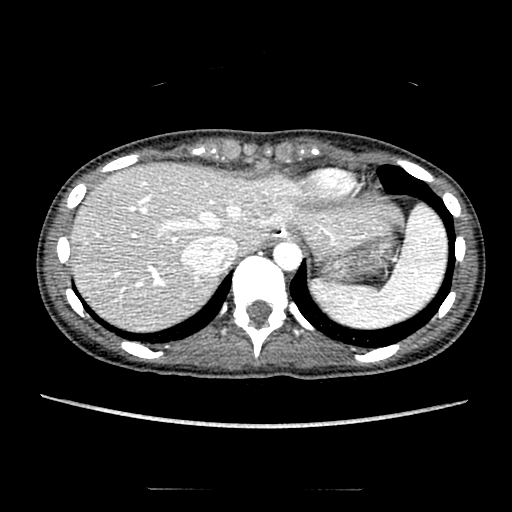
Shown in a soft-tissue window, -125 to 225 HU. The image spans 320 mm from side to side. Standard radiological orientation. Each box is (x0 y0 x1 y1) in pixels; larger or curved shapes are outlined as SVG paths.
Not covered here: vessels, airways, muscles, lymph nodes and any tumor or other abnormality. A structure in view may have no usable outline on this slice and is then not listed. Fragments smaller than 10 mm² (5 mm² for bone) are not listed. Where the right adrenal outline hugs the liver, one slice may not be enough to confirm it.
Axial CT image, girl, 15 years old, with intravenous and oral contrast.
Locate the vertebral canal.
At (246 300 272 322).
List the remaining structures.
- Liver: outline M154 162L192 163L241 178L281 174L301 182L313 202L322 207L368 198L386 200L400 209L405 226L385 235L362 239L344 251L319 258L311 252L306 238L290 224H274L267 230L262 244L236 259L208 299L189 316L155 331H128L97 314L79 292L71 260V232L82 202L106 178L122 169Z
- Right lung: outline M229 274L231 276L230 292L214 320L196 334L172 343H149L123 337L103 327L86 309L87 306L101 318L121 330L135 333L152 332L175 324L194 313L209 298L222 279Z
- Esophagus: (268 224 299 243)
- Left lung: outline M302 267L305 269V287L311 301L320 313L329 321L327 326L330 328L333 325H335L337 328L335 330L333 331L327 329L321 323L315 325L302 313L294 300L290 292V284Z; outline M451 261L449 289L435 312L422 325L396 341L380 345L372 342L370 338L371 333L385 330L410 320L418 315L432 302L444 283Z; outline M382 166H395L420 180L443 203L451 215V221L453 225V238L451 242L444 220L428 202L410 193H393L384 186L378 174V170Z
- Heart: (306 168 357 202)
- Spleen: outline M419 201L425 202L439 216L447 235L446 269L432 298L407 319L379 328H356L327 315L314 299L310 281L322 277L341 284L382 288L394 271L409 214Z
- Stomach: outline M387 235L396 236L395 249L386 265L372 276L359 281L343 282L316 274V264L318 262L348 252L366 240Z
- Bone: (57 238 69 261); (66 289 82 314); (68 184 85 207); outline M124 156H135V160L125 167L108 171L104 170V167L107 164Z; outline M124 342H132L139 344L153 352H159L160 354L156 357L151 358L134 355L123 348L122 344Z; (194 148 203 153); outline M250 256H259L280 271L287 303L295 305L311 327L303 326L292 313L288 304L284 308L285 317L281 324L267 335L256 355L250 336L236 323L234 317L236 309L232 283L234 273L239 264Z with a hole M256 299L265 300L272 307L268 318L269 324L260 329L248 324L249 319L245 310L246 306Z; outline M392 345L397 346L396 351L390 356L383 359L376 361H361L357 358V356L366 354L373 350Z; outline M400 161L410 162L419 166L430 175L431 179L427 181L412 175L399 163Z; (439 292 455 316); (444 193 459 215); (455 237 465 260)
- Body surface (skin): outline M200 128L261 132L308 128L358 134L407 150L446 173L473 207L485 250L483 290L466 328L444 350L422 363L394 373L360 379L213 381L127 371L82 351L52 320L38 286L36 252L50 205L64 183L100 154L141 138Z